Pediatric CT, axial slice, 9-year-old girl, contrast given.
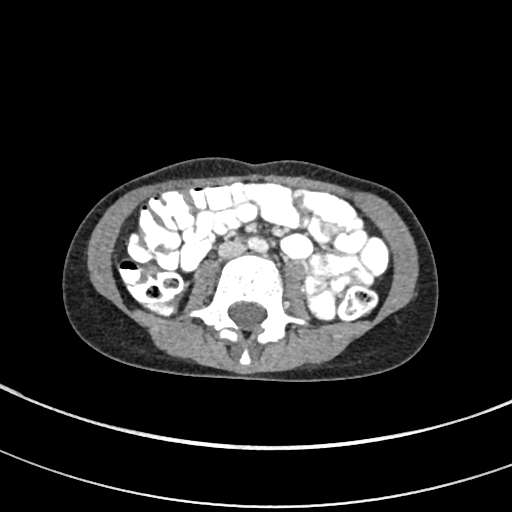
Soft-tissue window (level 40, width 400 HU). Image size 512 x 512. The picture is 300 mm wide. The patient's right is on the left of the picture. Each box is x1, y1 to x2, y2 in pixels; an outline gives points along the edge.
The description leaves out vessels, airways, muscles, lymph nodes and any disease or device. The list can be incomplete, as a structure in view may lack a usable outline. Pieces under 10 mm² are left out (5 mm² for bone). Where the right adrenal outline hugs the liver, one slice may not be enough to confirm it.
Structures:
Large intestine: outline [235, 181, 243, 183, 246, 203, 226, 209, 199, 210, 194, 224, 181, 231, 178, 271, 184, 280, 185, 290, 177, 313, 166, 318, 142, 307, 128, 291, 116, 268, 124, 256, 128, 234, 136, 229, 142, 201, 164, 190]; x1=337 y1=285 x2=379 y2=321. Small intestine: outline [246, 183, 273, 183, 317, 190, 343, 199, 359, 214, 367, 234, 378, 236, 385, 242, 388, 249, 385, 270, 371, 286, 349, 284, 335, 307, 335, 318, 321, 320, 310, 311, 304, 296, 308, 261, 289, 258, 279, 244, 283, 236, 295, 232, 303, 234, 307, 230, 254, 219, 220, 235, 196, 269, 185, 274, 180, 268, 183, 232, 195, 226, 202, 211, 224, 211, 247, 204, 250, 200, 245, 191]. The bones are at outline [245, 256, 267, 260, 275, 265, 281, 287, 283, 312, 304, 322, 287, 322, 282, 337, 276, 341, 258, 340, 258, 336, 264, 331, 261, 324, 267, 317, 267, 310, 256, 301, 240, 300, 229, 305, 227, 314, 236, 328, 226, 329, 236, 334, 234, 340, 221, 337, 221, 331, 212, 324, 207, 324, 201, 317, 191, 315, 195, 310, 206, 308, 213, 301, 225, 265, 231, 260]; x1=240 y1=351 x2=249 y2=364. Skin surface at outline [205, 157, 246, 162, 310, 162, 370, 180, 399, 195, 419, 221, 437, 271, 435, 319, 421, 347, 402, 364, 374, 375, 332, 381, 267, 381, 197, 377, 143, 369, 116, 361, 86, 343, 68, 319, 62, 294, 64, 262, 78, 227, 103, 197, 122, 184, 177, 162].